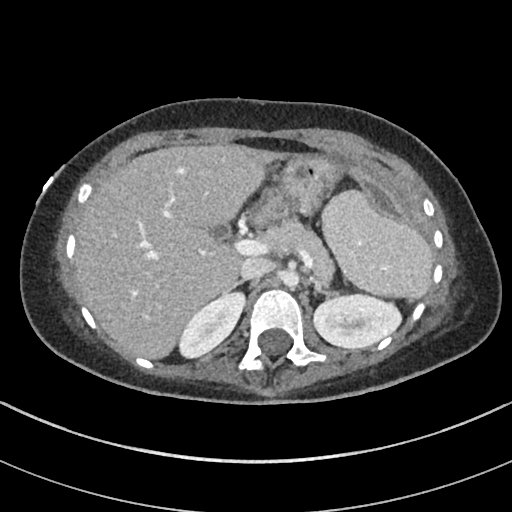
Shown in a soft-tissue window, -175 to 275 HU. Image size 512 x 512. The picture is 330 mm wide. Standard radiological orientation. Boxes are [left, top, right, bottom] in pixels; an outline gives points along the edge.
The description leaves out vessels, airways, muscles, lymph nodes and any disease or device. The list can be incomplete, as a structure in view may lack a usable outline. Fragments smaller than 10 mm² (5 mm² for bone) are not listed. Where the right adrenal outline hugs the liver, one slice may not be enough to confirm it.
Transverse CT slice, 13-year-old male, contrast given.
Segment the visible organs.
Liver at outline 186,146 247,148 274,152 283,157 264,165 264,178 232,218 208,228 209,235 216,242 229,247 240,257 237,275 187,319 166,355 149,358 115,340 89,307 77,275 78,227 92,197 118,169 145,154; about 112.7 cm² on this slice. The right kidney is at outline 233,292 241,292 244,295 244,304 237,321 228,334 216,346 199,356 190,358 183,356 179,351 179,342 184,328 190,319 207,304; about 10.5 cm² on this slice. Right adrenal gland: outline 240,279 244,279 245,281 233,289 225,293 222,293. Stomach: outline 304,155 322,156 336,162 343,169 344,176 327,189 314,212 293,212 284,219 259,228 254,227 246,214 247,209 258,201 266,187 277,184 283,169 292,159; about 16.2 cm² on this slice. The pancreas is at outline 283,222 295,222 305,226 311,230 324,245 335,266 334,275 327,285 316,277 313,270 312,258 307,252 294,250 291,253 279,253 256,237 258,232; about 9.0 cm² on this slice. The spinal canal is at [258, 329, 290, 354]. Left kidney: outline 350,294 371,296 391,304 401,314 399,324 387,336 362,347 342,347 328,341 316,329 314,313 327,300; about 15.1 cm² on this slice. The left adrenal gland is at [315, 287, 338, 295]. Spleen: outline 349,189 360,191 374,211 411,228 427,243 431,252 431,277 422,295 389,297 372,293 356,285 341,270 324,238 321,215 334,196; about 33.3 cm² on this slice. The skeleton is at [66, 235, 75, 257]; [78, 184, 91, 202]; [82, 308, 95, 327]; [136, 358, 152, 368]; outline 272,290 283,291 295,301 300,312 303,343 310,352 324,355 325,358 322,361 314,360 304,365 295,364 287,356 294,344 294,340 285,329 276,325 263,330 257,336 257,346 261,352 254,359 261,363 261,367 258,369 241,369 239,367 249,347 250,320 254,305 264,293; [378, 337, 391, 349]; [413, 304, 423, 319]; [423, 200, 433, 215]; [434, 231, 442, 247]; [434, 265, 441, 282]. The outer skin contour is at outline 200,98 251,98 348,106 388,120 418,138 455,176 491,244 501,280 501,305 489,334 466,354 385,389 329,401 278,405 236,405 143,393 93,375 56,354 34,331 24,310 20,291 22,243 40,192 64,163 114,126 161,105.